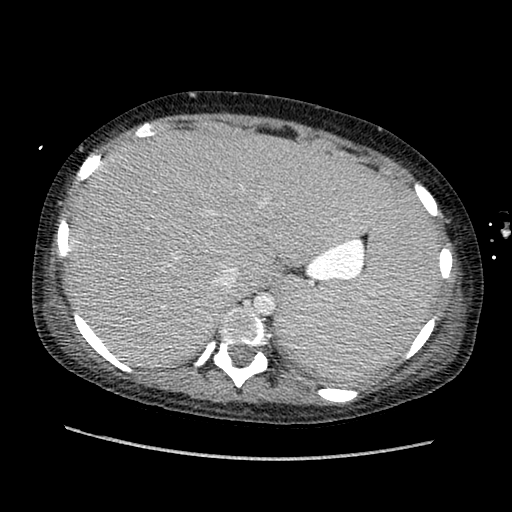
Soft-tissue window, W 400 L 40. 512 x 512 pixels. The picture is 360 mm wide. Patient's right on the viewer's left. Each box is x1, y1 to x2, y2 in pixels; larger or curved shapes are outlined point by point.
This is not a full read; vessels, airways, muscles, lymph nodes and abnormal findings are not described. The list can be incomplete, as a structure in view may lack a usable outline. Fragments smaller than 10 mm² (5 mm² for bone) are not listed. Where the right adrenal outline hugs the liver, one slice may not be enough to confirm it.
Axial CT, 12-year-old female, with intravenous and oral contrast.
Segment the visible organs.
[{"structure": "spinal canal", "location": ["x1=230 y1=343 x2=253 y2=364"]},
{"structure": "esophagus", "location": ["x1=269 y1=264 x2=284 y2=278"]},
{"structure": "liver", "location": ["outline [190, 128, 221, 128, 270, 135, 361, 164, 394, 190, 400, 233, 388, 254, 367, 263, 367, 232, 330, 245, 300, 266, 273, 263, 267, 272, 267, 285, 225, 308, 207, 343, 193, 358, 172, 366, 137, 367, 116, 357, 72, 302, 67, 284, 72, 213, 85, 183, 108, 154, 150, 136]"]},
{"structure": "spleen", "location": ["outline [404, 191, 413, 192, 420, 200, 435, 234, 438, 277, 432, 302, 416, 332, 377, 371, 345, 380, 326, 377, 312, 369, 298, 350, 278, 334, 275, 326, 276, 288, 288, 275, 301, 278, 312, 288, 334, 279, 351, 281, 373, 260, 391, 255, 404, 234, 398, 205, 398, 196]"]},
{"structure": "stomach", "location": ["x1=304 y1=238 x2=366 y2=281"]},
{"structure": "skeleton", "location": ["x1=57 y1=221 x2=68 y2=255", "outline [76, 314, 84, 321, 108, 351, 119, 362, 127, 366, 130, 369, 130, 371, 125, 371, 114, 365, 89, 344, 76, 325, 74, 318]", "outline [92, 156, 99, 156, 100, 161, 87, 177, 81, 179, 79, 175, 80, 169, 84, 162]", "x1=136 y1=124 x2=153 y2=136", "x1=196 y1=342 x2=215 y2=365", "outline [227, 337, 229, 340, 231, 340, 232, 343, 227, 344, 226, 350, 231, 360, 231, 365, 235, 370, 241, 371, 247, 367, 253, 361, 254, 357, 258, 352, 261, 352, 265, 356, 267, 361, 267, 365, 264, 370, 251, 375, 239, 387, 234, 383, 234, 381, 224, 370, 215, 363, 214, 360, 214, 356, 219, 351, 220, 345, 226, 342, 225, 338]", "outline [255, 318, 257, 318, 261, 322, 263, 338, 260, 341, 264, 343, 252, 344, 248, 341, 242, 341, 242, 339, 245, 338, 251, 342, 257, 335]", "x1=245 y1=312 x2=251 y2=317", "x1=318 y1=388 x2=356 y2=402", "outline [432, 319, 434, 325, 427, 339, 417, 351, 409, 357, 407, 357, 406, 356, 410, 350, 413, 341, 421, 329]", "outline [416, 185, 422, 187, 432, 197, 437, 209, 437, 213, 435, 215, 431, 214, 422, 203, 416, 193]", "x1=439 y1=248 x2=452 y2=278"]},
{"structure": "outer skin contour", "location": ["outline [200, 90, 280, 96, 355, 116, 394, 134, 441, 173, 471, 222, 483, 272, 483, 296, 473, 348, 455, 377, 427, 395, 375, 413, 328, 423, 272, 425, 212, 419, 138, 403, 78, 377, 48, 352, 34, 322, 32, 268, 42, 207, 56, 174, 82, 141, 117, 116, 162, 96]"]}]